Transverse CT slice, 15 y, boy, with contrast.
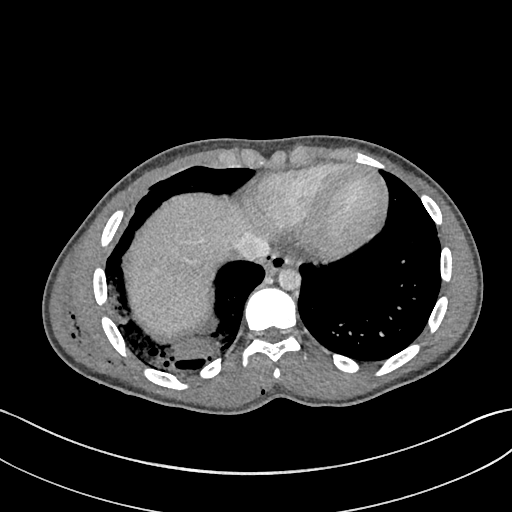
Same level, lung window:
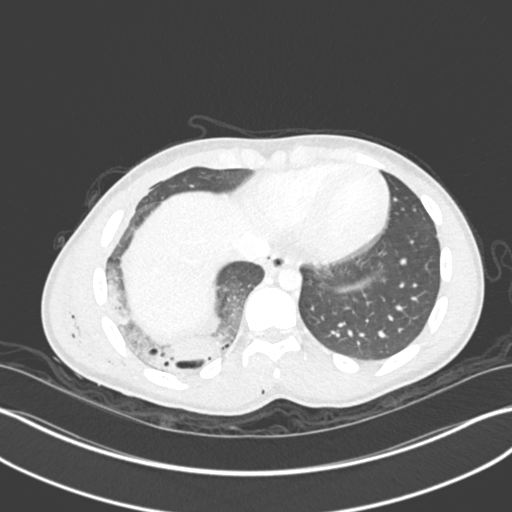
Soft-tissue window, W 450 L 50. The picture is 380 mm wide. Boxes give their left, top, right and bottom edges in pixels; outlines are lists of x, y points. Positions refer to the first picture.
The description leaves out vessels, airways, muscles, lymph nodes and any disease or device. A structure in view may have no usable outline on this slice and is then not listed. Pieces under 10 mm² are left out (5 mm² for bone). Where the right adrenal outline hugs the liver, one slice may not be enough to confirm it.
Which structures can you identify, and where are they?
- Right lung: outline (195, 166) (214, 170) (246, 168) (251, 171) (251, 174) (240, 185) (227, 193) (183, 191) (164, 199) (133, 231) (129, 245) (120, 258) (121, 280) (115, 273) (107, 272) (106, 262) (108, 258) (128, 227) (138, 203) (149, 192) (150, 188) (162, 180); left=216, top=260, right=263, bottom=335
- Liver: outline (187, 193) (236, 199) (275, 243) (257, 259) (223, 261) (211, 281) (212, 305) (206, 323) (184, 339) (161, 342) (140, 326) (131, 311) (124, 261) (130, 244) (153, 212) (166, 200)
- Heart: outline (330, 163) (358, 164) (376, 171) (386, 187) (387, 205) (380, 228) (369, 239) (340, 257) (322, 260) (307, 256) (272, 236) (244, 207) (242, 196) (247, 188) (267, 174)
- Esophagus: left=264, top=250, right=291, bottom=273
- Spinal canal: left=265, top=327, right=280, bottom=342
- Left lung: outline (383, 172) (392, 174) (410, 189) (435, 225) (439, 241) (439, 290) (423, 328) (408, 345) (383, 359) (357, 359) (324, 346) (304, 324) (298, 310) (302, 285) (300, 268) (304, 264) (326, 267) (352, 257) (382, 231) (390, 205)
- Skeleton: left=93, top=268, right=107, bottom=304; outline (117, 211) (122, 212) (121, 220) (110, 241) (106, 245) (102, 245) (101, 236) (103, 229) (110, 217); outline (104, 317) (110, 319) (120, 333) (124, 342) (124, 356) (116, 350) (105, 334) (102, 327) (102, 318); outline (149, 368) (171, 374) (179, 382) (187, 386) (183, 389) (178, 390) (154, 383) (149, 380) (144, 373) (145, 370); left=200, top=358, right=220, bottom=378; outline (289, 337) (295, 339) (299, 344) (299, 349) (285, 351) (275, 361) (265, 353) (256, 351) (250, 354) (247, 357) (247, 363) (245, 365) (243, 364) (243, 353) (255, 339) (274, 344); left=246, top=288, right=295, bottom=330; left=274, top=368, right=279, bottom=377; left=333, top=354, right=358, bottom=372; outline (359, 153) (379, 162) (383, 167) (371, 166) (366, 163) (360, 163) (356, 161) (358, 156) (357, 155); outline (412, 345) (417, 345) (419, 347) (417, 353) (412, 358) (387, 373) (381, 375) (376, 374) (388, 359); outline (423, 195) (431, 198) (439, 208) (442, 216) (441, 223) (437, 223) (424, 206) (422, 202); outline (442, 297) (446, 298) (447, 307) (440, 324) (433, 332) (431, 331) (428, 321) (436, 303); left=440, top=247, right=452, bottom=281
- Outer skin contour: outline (297, 136) (341, 136) (386, 148) (427, 174) (459, 210) (479, 255) (483, 291) (479, 314) (469, 337) (447, 362) (414, 381) (351, 405) (317, 407) (280, 397) (249, 411) (222, 414) (164, 405) (124, 393) (82, 375) (58, 355) (44, 328) (42, 302) (46, 282) (68, 241) (117, 182) (153, 156) (189, 142) (214, 138) (275, 140)